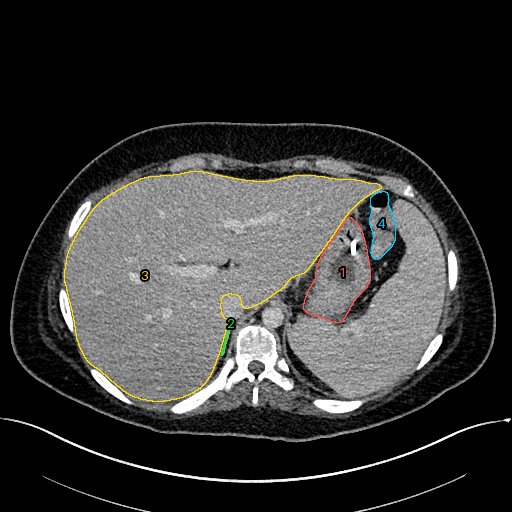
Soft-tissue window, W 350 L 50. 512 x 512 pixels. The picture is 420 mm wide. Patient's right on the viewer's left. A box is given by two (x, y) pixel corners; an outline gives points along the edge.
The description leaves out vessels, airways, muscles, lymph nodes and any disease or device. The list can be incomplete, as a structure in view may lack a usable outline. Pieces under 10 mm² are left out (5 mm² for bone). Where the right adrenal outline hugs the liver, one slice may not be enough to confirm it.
Transverse CT slice, male aged 15, contrast given.
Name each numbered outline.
1: stomach
2: right adrenal gland
3: liver
4: large intestine
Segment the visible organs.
- Spinal canal: (248, 361)-(263, 373)
- Liver: outline (189, 171) (254, 181) (315, 175) (377, 183) (381, 188) (361, 200) (347, 214) (304, 273) (292, 277) (266, 300) (244, 308) (237, 295) (229, 293) (222, 297) (221, 313) (227, 319) (227, 326) (213, 370) (200, 388) (176, 399) (140, 399) (123, 391) (84, 357) (76, 339) (64, 282) (66, 257) (78, 230) (102, 199) (140, 178)
- Spleen: outline (399, 199) (409, 202) (421, 212) (439, 241) (445, 266) (443, 306) (431, 340) (405, 378) (367, 395) (343, 395) (322, 381) (298, 357) (290, 346) (288, 332) (293, 323) (307, 318) (322, 319) (345, 329) (357, 329) (363, 325) (372, 299) (394, 275) (406, 251) (393, 209) (394, 202)
- Stomach: outline (348, 217) (359, 225) (363, 233) (370, 280) (343, 320) (335, 322) (307, 313) (303, 309) (303, 303) (315, 278) (321, 255)
- Large intestine: (369, 191)-(395, 259)
- Right adrenal gland: outline (230, 321) (233, 321) (233, 323) (229, 330) (224, 352) (221, 355) (226, 332)
- Bones: outline (62, 290) (65, 292) (68, 300) (72, 319) (71, 329) (69, 328) (60, 308) (60, 293); outline (86, 202) (90, 203) (88, 212) (77, 229) (72, 235) (70, 235) (69, 231) (72, 220) (80, 207); outline (92, 370) (96, 370) (99, 372) (111, 384) (116, 387) (129, 401) (129, 403) (116, 397) (105, 389) (95, 379) (92, 374); outline (251, 325) (260, 326) (273, 335) (277, 354) (273, 368) (289, 381) (291, 387) (285, 389) (268, 377) (258, 379) (258, 376) (265, 369) (265, 365) (258, 359) (252, 359) (247, 364) (248, 371) (254, 377) (252, 381) (247, 377) (234, 381) (229, 388) (224, 386) (217, 390) (198, 406) (184, 412) (175, 412) (172, 409) (175, 405) (212, 383) (219, 376) (227, 361) (231, 360) (233, 364) (225, 377) (225, 381) (228, 381) (238, 368) (236, 361) (237, 336) (242, 329); (252, 388)-(257, 403); (278, 360)-(288, 371); (315, 400)-(361, 413); (404, 187)-(409, 194); outline (438, 335) (441, 336) (441, 342) (438, 348) (432, 356) (419, 368) (418, 365) (428, 346) (431, 341); (448, 252)-(457, 288)
- Skin surface: outline (180, 122) (337, 124) (384, 136) (416, 154) (443, 181) (461, 207) (489, 271) (495, 301) (495, 334) (483, 364) (468, 379) (412, 413) (370, 429) (310, 441) (157, 433) (98, 413) (33, 377) (20, 364) (12, 347) (10, 312) (18, 273) (38, 227) (70, 181) (99, 154) (143, 130)